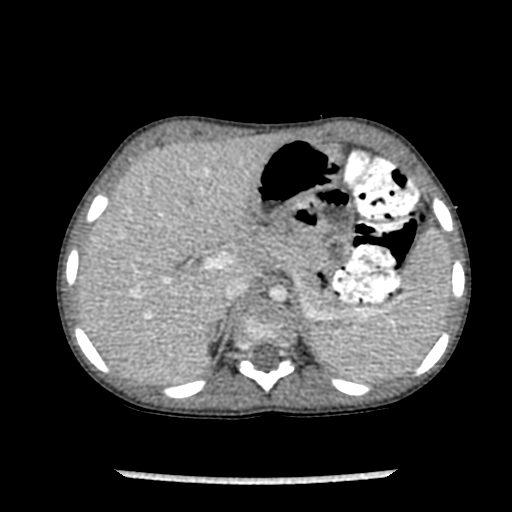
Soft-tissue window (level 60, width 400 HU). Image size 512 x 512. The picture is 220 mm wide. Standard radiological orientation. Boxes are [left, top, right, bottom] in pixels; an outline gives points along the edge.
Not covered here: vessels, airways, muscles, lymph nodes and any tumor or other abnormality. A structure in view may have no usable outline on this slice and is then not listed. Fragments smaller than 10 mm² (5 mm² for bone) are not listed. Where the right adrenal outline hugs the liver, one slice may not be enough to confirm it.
Transverse CT slice, boy under 2 years old, contrast-enhanced.
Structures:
[{"structure": "spinal canal", "location": ["[253, 343, 280, 369]"]},
{"structure": "liver", "location": ["outline 265,134 286,137 261,160 250,182 246,204 253,236 272,263 250,279 234,281 227,287 227,304 221,321 208,336 209,368 195,379 167,383 141,381 120,373 88,337 80,317 77,291 86,242 106,211 113,190 138,158 158,146 227,141"], "area": "about 62.5 cm² on this slice"},
{"structure": "spleen", "location": ["outline 432,227 438,229 447,245 451,268 447,311 433,345 411,370 396,379 362,382 336,373 316,353 310,333 320,324 363,325 388,313 402,296 408,268 421,238"], "area": "about 18.6 cm² on this slice"},
{"structure": "stomach", "location": ["outline 290,138 342,141 350,143 352,147 338,184 287,203 272,221 261,223 250,209 250,188 264,159 278,144"], "area": "about 9.9 cm² on this slice"},
{"structure": "pancreas", "location": ["outline 260,231 271,232 296,248 301,253 311,272 316,290 320,294 336,298 347,309 328,310 315,307 311,303 300,281 272,257 258,241 256,234"], "area": "about 3.5 cm² on this slice"},
{"structure": "small intestine", "location": ["outline 339,186 346,190 352,199 353,224 349,234 336,237 327,245 326,254 331,263 328,294 318,290 312,268 299,248 269,229 259,230 254,221 262,225 270,224 288,204 320,190", "[419, 205, 429, 226]"], "area": "about 8.8 cm² on this slice"},
{"structure": "large intestine", "location": ["outline 356,147 371,150 398,166 421,193 418,208 420,235 405,269 402,288 378,308 348,305 330,289 333,263 328,248 333,241 349,236 355,225 354,198 342,185 342,175 349,154"], "area": "about 19.3 cm² on this slice"},
{"structure": "right adrenal gland", "location": ["[213, 314, 227, 341]"]},
{"structure": "skeleton", "location": ["[66, 250, 78, 284]", "[75, 328, 108, 371]", "[87, 195, 107, 221]", "[165, 380, 204, 398]", "outline 243,361 248,361 255,370 264,373 269,373 273,370 276,370 279,367 279,365 284,361 288,361 290,365 293,367 293,370 288,374 279,377 266,390 253,378 243,374 240,371 240,364", "[332, 379, 368, 395]", "[416, 334, 448, 374]", "[433, 199, 452, 231]", "[451, 261, 464, 296]"]},
{"structure": "outer skin contour", "location": ["outline 184,115 264,123 356,117 394,130 416,149 438,178 457,212 467,245 471,276 469,306 460,337 448,360 426,384 392,405 361,413 200,419 136,409 112,395 90,376 66,339 58,310 56,276 66,229 92,181 130,134 151,122"]}]